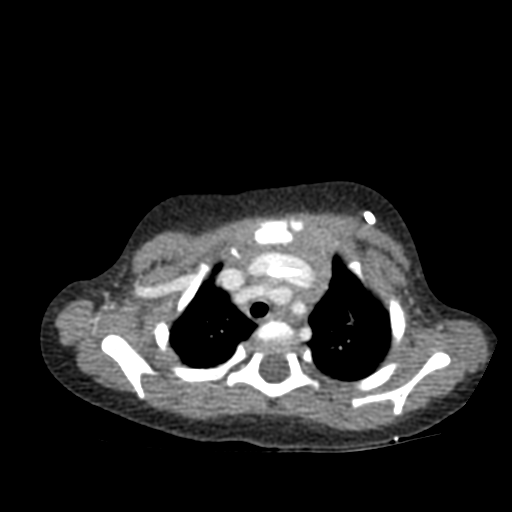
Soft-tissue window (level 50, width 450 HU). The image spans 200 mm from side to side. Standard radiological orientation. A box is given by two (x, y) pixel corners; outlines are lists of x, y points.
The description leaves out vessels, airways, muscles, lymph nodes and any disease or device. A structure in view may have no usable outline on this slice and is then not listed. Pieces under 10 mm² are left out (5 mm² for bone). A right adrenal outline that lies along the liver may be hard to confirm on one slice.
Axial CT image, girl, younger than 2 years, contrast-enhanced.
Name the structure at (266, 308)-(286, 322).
Esophagus.
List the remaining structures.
Spinal canal: (261, 355)-(287, 379)
Right lung: outline (217, 265) (220, 267) (214, 276) (215, 283) (228, 294) (239, 310) (247, 314) (256, 302) (266, 304) (268, 309) (257, 319) (251, 335) (237, 346) (226, 361) (213, 367) (192, 367) (183, 363) (173, 350) (169, 341) (170, 329); 8.0 cm²
Left lung: outline (336, 261) (383, 309) (389, 324) (385, 353) (367, 374) (355, 378) (341, 378) (319, 367) (310, 346) (314, 334) (310, 316) (330, 287); 9.6 cm²
Bones: outline (109, 335) (117, 335) (122, 338) (153, 372) (143, 372) (140, 374) (140, 385) (144, 394) (143, 397) (140, 397) (119, 364) (102, 349) (102, 341); (156, 326)-(167, 345); outline (240, 345) (243, 347) (245, 356) (230, 366) (223, 375) (217, 379) (190, 382) (182, 379) (176, 374) (174, 370) (174, 368) (176, 367) (204, 370) (218, 368) (224, 365) (233, 357); outline (203, 264) (207, 267) (207, 270) (201, 278) (193, 295) (188, 300) (185, 307) (179, 311) (178, 302) (189, 291) (194, 280) (194, 276) (199, 272); outline (256, 353) (262, 354) (258, 365) (258, 373) (265, 382) (269, 384) (278, 384) (290, 376) (291, 371) (286, 355) (288, 353) (293, 353) (295, 354) (301, 372) (309, 379) (316, 382) (317, 386) (307, 383) (295, 387) (281, 395) (270, 396) (245, 382) (236, 382) (232, 385) (229, 385) (227, 383) (228, 376) (245, 367); (256, 227)-(289, 241); (258, 321)-(292, 340); (350, 262)-(360, 274); outline (436, 352) (442, 352) (446, 354) (450, 359) (449, 363) (423, 376) (413, 386) (405, 397) (405, 400) (401, 407) (401, 411) (399, 413) (394, 413) (394, 403) (390, 399) (363, 403) (355, 407) (353, 405) (352, 401) (354, 399) (389, 392) (405, 385) (420, 371) (427, 361); (359, 364)-(395, 390); (391, 306)-(402, 333)
Skin surface: outline (323, 180) (355, 181) (382, 194) (407, 225) (433, 292) (445, 303) (479, 317) (494, 332) (496, 342) (487, 365) (473, 391) (456, 412) (416, 438) (387, 447) (344, 453) (276, 452) (246, 443) (193, 441) (140, 425) (84, 401) (49, 372) (39, 345) (40, 325) (48, 304) (68, 284) (91, 278) (110, 266) (139, 221) (156, 204) (182, 193) (236, 192)